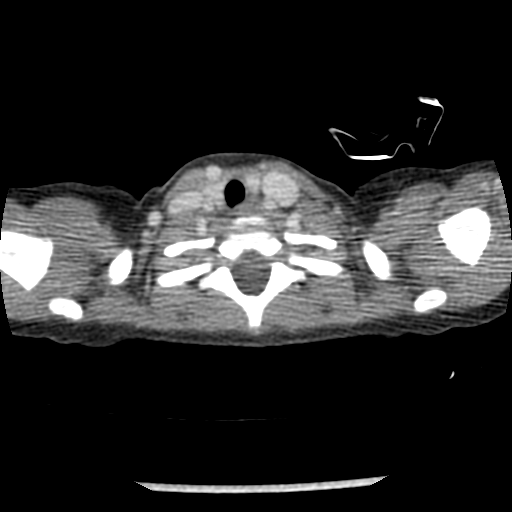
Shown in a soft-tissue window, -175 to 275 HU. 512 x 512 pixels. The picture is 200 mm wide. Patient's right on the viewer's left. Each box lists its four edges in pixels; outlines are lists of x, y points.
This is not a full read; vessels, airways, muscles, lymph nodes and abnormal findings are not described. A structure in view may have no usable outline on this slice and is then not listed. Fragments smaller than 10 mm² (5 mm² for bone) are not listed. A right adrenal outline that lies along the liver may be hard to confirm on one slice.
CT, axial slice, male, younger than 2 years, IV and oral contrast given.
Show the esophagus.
At left=242, top=198, right=263, bottom=214.
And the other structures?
- Spinal canal: outline (248, 251) (259, 252) (264, 255) (269, 262) (269, 279) (258, 294) (248, 294) (240, 291) (234, 283) (232, 277) (231, 268) (235, 259) (242, 253)
- Bones: outline (3, 231) (13, 231) (36, 238) (49, 239) (52, 243) (52, 252) (46, 268) (47, 271) (29, 290) (1, 269) (0, 246); left=49, top=298, right=82, bottom=319; left=108, top=249, right=131, bottom=284; outline (207, 262) (211, 264) (209, 271) (202, 273) (189, 280) (186, 280) (180, 285) (163, 287) (159, 284) (157, 280) (162, 274) (194, 265) (204, 264); left=164, top=238, right=214, bottom=257; outline (274, 262) (281, 262) (293, 270) (303, 272) (304, 278) (293, 281) (268, 302) (263, 309) (261, 320) (257, 326) (251, 327) (249, 325) (246, 312) (229, 296) (211, 287) (203, 288) (200, 286) (201, 280) (219, 267) (225, 266) (229, 269) (235, 285) (243, 294) (247, 296) (258, 296) (268, 283) (272, 270) (271, 264); outline (250, 232) (266, 232) (271, 237) (274, 237) (281, 244) (281, 247) (277, 252) (271, 256) (266, 256) (253, 248) (244, 249) (233, 260) (219, 254) (219, 246) (231, 234) (244, 234); left=235, top=216, right=263, bottom=224; left=284, top=232, right=336, bottom=249; outline (292, 254) (302, 257) (311, 257) (327, 260) (336, 263) (342, 269) (337, 275) (320, 275) (309, 271) (305, 267) (290, 263) (288, 259); left=363, top=241, right=390, bottom=279; left=414, top=289, right=446, bottom=311; outline (475, 207) (485, 212) (491, 225) (489, 228) (490, 238) (478, 262) (472, 266) (454, 256) (446, 247) (446, 244) (442, 241) (443, 239) (440, 236) (438, 226) (443, 220) (465, 209)
- Skin surface: outline (222, 152) (279, 156) (350, 193) (372, 178) (398, 168) (445, 169) (480, 160) (491, 162) (503, 194) (511, 242) (509, 288) (503, 312) (485, 323) (452, 327) (428, 335) (360, 335) (264, 347) (147, 339) (88, 346) (17, 335) (12, 330) (4, 295) (7, 275) (0, 265) (4, 214) (11, 190) (77, 182) (114, 186) (140, 197) (165, 182) (191, 160)